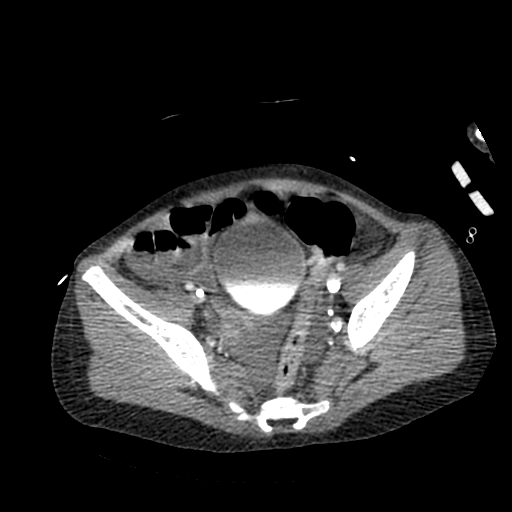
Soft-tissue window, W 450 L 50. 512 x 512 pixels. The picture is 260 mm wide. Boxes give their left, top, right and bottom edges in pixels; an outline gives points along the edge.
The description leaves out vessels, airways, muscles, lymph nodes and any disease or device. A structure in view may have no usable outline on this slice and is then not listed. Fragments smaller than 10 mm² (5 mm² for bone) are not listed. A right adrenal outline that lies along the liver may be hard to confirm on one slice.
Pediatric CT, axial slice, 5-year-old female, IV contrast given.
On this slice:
[{"structure": "large intestine", "location": ["outline (188, 204) (212, 206) (206, 242) (199, 262) (188, 273) (174, 279) (150, 278) (137, 272) (126, 257) (126, 247) (130, 240) (171, 209)", "outline (263, 190) (340, 200) (353, 210) (356, 217) (355, 239) (350, 251) (328, 261) (324, 267) (299, 366) (284, 391) (277, 384) (279, 363) (310, 273) (312, 257) (285, 225) (258, 208) (253, 195)"]},
{"structure": "small intestine", "location": ["outline (230, 196) (238, 196) (243, 199) (248, 206) (248, 211) (246, 214) (223, 228) (214, 239) (209, 241) (208, 235) (214, 206) (219, 200)"]},
{"structure": "urinary bladder", "location": ["outline (252, 215) (270, 220) (289, 234) (300, 246) (305, 260) (296, 292) (283, 307) (271, 313) (253, 311) (238, 302) (220, 281) (215, 267) (215, 249) (222, 235) (238, 221)"]},
{"structure": "bones", "location": ["outline (92, 266) (99, 266) (112, 283) (134, 303) (142, 304) (140, 306) (146, 311) (185, 328) (193, 335) (205, 354) (205, 364) (214, 386) (213, 390) (203, 388) (189, 374) (183, 372) (155, 340) (117, 313) (82, 278)", "left=229, top=402, right=242, bottom=412", "outline (278, 397) (289, 397) (296, 403) (307, 405) (317, 404) (326, 400) (329, 403) (329, 406) (326, 411) (311, 417) (305, 423) (305, 425) (299, 429) (293, 426) (298, 420) (297, 417) (269, 417) (265, 420) (265, 422) (271, 427) (271, 429) (269, 431) (265, 431) (258, 424) (256, 417) (262, 411) (262, 405) (264, 403)", "outline (408, 252) (413, 252) (414, 262) (403, 294) (377, 333) (367, 343) (361, 347) (356, 347) (350, 341) (347, 331) (347, 325) (354, 306) (372, 291)"]},
{"structure": "skin surface", "location": ["outline (256, 164) (301, 164) (338, 176) (393, 208) (432, 220) (461, 247) (485, 297) (494, 334) (491, 353) (473, 388) (440, 409) (373, 437) (237, 453) (175, 447) (93, 427) (75, 419) (56, 394) (51, 360) (56, 320) (76, 259) (95, 240) (163, 194) (202, 176)"]}]